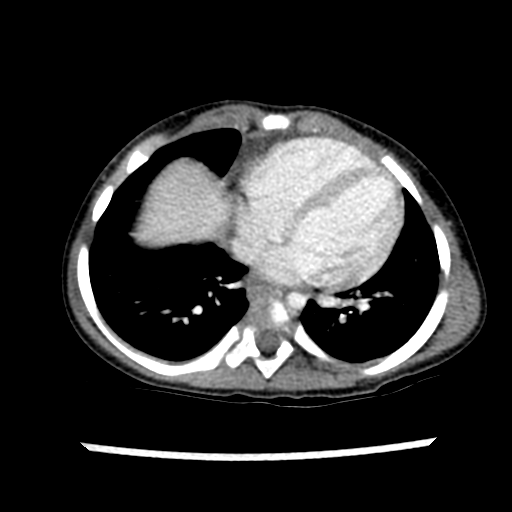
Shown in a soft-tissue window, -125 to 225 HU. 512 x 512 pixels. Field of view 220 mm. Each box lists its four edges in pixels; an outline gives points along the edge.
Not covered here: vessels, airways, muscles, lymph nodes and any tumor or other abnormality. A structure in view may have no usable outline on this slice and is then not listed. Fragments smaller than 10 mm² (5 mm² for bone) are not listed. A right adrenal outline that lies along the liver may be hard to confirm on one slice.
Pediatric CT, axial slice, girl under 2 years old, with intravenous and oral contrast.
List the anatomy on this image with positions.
Spinal canal: left=256, top=329, right=281, bottom=354
Right lung: outline (216, 129) (233, 129) (240, 136) (237, 152) (226, 172) (221, 175) (201, 159) (189, 155) (171, 159) (158, 170) (135, 201) (125, 233) (135, 248) (147, 252) (180, 245) (213, 244) (220, 248) (246, 268) (238, 279) (224, 286) (229, 290) (243, 290) (247, 308) (202, 353) (187, 359) (165, 359) (135, 347) (106, 321) (96, 303) (90, 281) (90, 249) (98, 221) (116, 190) (131, 174) (160, 148) (192, 134)
Left lung: outline (406, 193) (417, 204) (435, 242) (439, 267) (431, 305) (414, 332) (392, 351) (362, 361) (336, 357) (308, 333) (301, 319) (302, 313) (311, 301) (320, 308) (337, 310) (336, 320) (345, 324) (349, 316) (361, 316) (369, 311) (374, 300) (394, 296) (389, 289) (363, 292) (361, 288) (380, 271) (394, 250) (406, 222)
Heart: outline (299, 138) (329, 138) (363, 150) (387, 171) (401, 193) (403, 224) (388, 257) (366, 280) (342, 291) (307, 292) (286, 287) (245, 263) (234, 245) (233, 209) (244, 174) (272, 146)
Esophagus: left=248, top=283, right=283, bottom=299
Right breast: outline (222, 102) (224, 103) (222, 107) (180, 125) (160, 131) (143, 141) (108, 178) (89, 208) (84, 213) (80, 211) (90, 189) (100, 173) (128, 144) (138, 136) (149, 128) (173, 116) (201, 106)
Left breast: outline (333, 113) (354, 120) (374, 130) (421, 165) (432, 176) (443, 191) (455, 213) (457, 225) (453, 226) (447, 221) (418, 178) (400, 160) (359, 131) (333, 118)
Liver: outline (179, 158) (196, 160) (213, 174) (227, 199) (226, 221) (217, 234) (206, 240) (162, 246) (147, 244) (143, 242) (139, 229) (140, 208) (156, 177) (169, 163)
Bones: outline (83, 248) (87, 251) (89, 284) (93, 296) (95, 314) (109, 334) (131, 352) (169, 366) (185, 366) (196, 364) (203, 359) (220, 343) (233, 327) (237, 330) (237, 339) (224, 352) (218, 363) (208, 370) (166, 375) (147, 368) (120, 350) (101, 330) (90, 314) (80, 291) (77, 275) (78, 258); left=92, top=187, right=112, bottom=219; left=127, top=150, right=147, bottom=172; outline (247, 328) (253, 335) (254, 343) (259, 354) (256, 356) (247, 355) (237, 365) (232, 367) (226, 362) (226, 356) (236, 349) (243, 339) (244, 330); left=256, top=342, right=292, bottom=377; left=264, top=115, right=288, bottom=128; left=275, top=303, right=287, bottom=320; left=295, top=326, right=322, bottom=355; outline (442, 294) (446, 297) (445, 306) (439, 321) (427, 339) (411, 355) (393, 367) (374, 374) (366, 373) (366, 370) (380, 364) (390, 357) (417, 332) (426, 319) (437, 298); outline (385, 156) (388, 156) (410, 179) (417, 191) (420, 198) (419, 200) (401, 184) (399, 180) (382, 162) (382, 159); left=434, top=226, right=450, bottom=272
Skin surface: outline (218, 100) (255, 100) (328, 108) (370, 124) (410, 150) (431, 171) (451, 199) (481, 273) (485, 289) (485, 317) (473, 340) (454, 357) (432, 369) (397, 381) (366, 397) (347, 401) (188, 397) (137, 381) (97, 355) (76, 332) (62, 295) (62, 260) (76, 215) (94, 181) (133, 138) (173, 114)